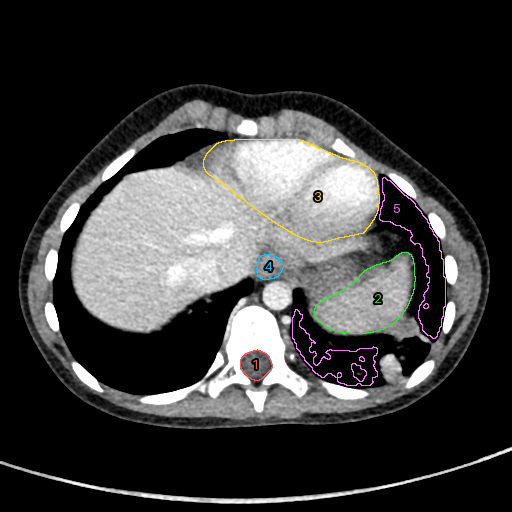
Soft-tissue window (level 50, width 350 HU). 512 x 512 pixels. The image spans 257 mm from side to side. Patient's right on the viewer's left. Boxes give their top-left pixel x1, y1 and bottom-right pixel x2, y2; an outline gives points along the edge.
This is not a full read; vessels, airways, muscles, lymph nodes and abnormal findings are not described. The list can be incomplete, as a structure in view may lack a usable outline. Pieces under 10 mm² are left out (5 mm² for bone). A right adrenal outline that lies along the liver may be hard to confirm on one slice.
Pediatric CT, axial slice, girl aged 9, with contrast.
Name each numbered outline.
1: spinal canal
2: spleen
3: heart
4: esophagus
5: left lung
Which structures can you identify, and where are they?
| Label | Position |
|---|---|
| Spinal canal | x1=240 y1=349 x2=272 y2=380 |
| Right lung | outline [113, 178, 117, 178, 116, 181, 99, 196, 77, 224, 65, 264, 65, 291, 69, 303, 79, 320, 100, 339, 125, 348, 150, 348, 162, 344, 182, 332, 183, 326, 197, 311, 201, 310, 208, 318, 219, 300, 245, 289, 227, 314, 219, 346, 209, 366, 196, 381, 183, 387, 136, 393, 109, 385, 78, 360, 62, 332, 54, 301, 54, 280, 62, 243, 83, 206]; outline [191, 130, 206, 130, 209, 132, 215, 132, 219, 136, 214, 141, 200, 145, 196, 149, 186, 153, 179, 159, 174, 159, 170, 163, 144, 167, 133, 171, 127, 171, 124, 169, 133, 158, 153, 142, 166, 136, 173, 136]; about 28.0 cm² on this slice |
| Left lung | outline [295, 309, 302, 314, 299, 325, 315, 342, 311, 343, 309, 350, 316, 353, 313, 358, 313, 362, 316, 365, 323, 356, 328, 359, 330, 357, 325, 352, 329, 349, 355, 351, 359, 348, 376, 347, 377, 353, 373, 357, 375, 361, 373, 365, 377, 371, 377, 376, 372, 378, 373, 382, 370, 385, 361, 385, 359, 383, 356, 385, 346, 385, 338, 382, 337, 378, 330, 373, 324, 377, 315, 373, 296, 348, 296, 344, 292, 338, 292, 317] with a hole [353, 363, 359, 365, 366, 372, 361, 381, 353, 375, 351, 368]; outline [383, 177, 390, 180, 415, 203, 439, 241, 445, 277, 445, 306, 441, 326, 435, 338, 422, 330, 418, 318, 419, 305, 424, 299, 423, 294, 429, 281, 426, 276, 428, 266, 422, 256, 422, 249, 418, 243, 414, 244, 410, 240, 412, 235, 409, 230, 379, 219, 384, 199]; about 15.7 cm² on this slice |
| Heart | outline [234, 139, 299, 139, 364, 164, 377, 179, 379, 203, 374, 219, 363, 233, 328, 241, 310, 241, 295, 235, 205, 171, 203, 159, 206, 153, 216, 143]; about 31.9 cm² on this slice |
| Esophagus | x1=256 y1=254 x2=283 y2=279; about 1.5 cm² on this slice |
| Liver | outline [163, 167, 186, 168, 207, 176, 254, 211, 306, 242, 327, 243, 366, 235, 370, 239, 370, 247, 345, 251, 311, 265, 288, 270, 278, 255, 265, 252, 257, 257, 254, 273, 201, 295, 155, 329, 138, 331, 108, 323, 93, 315, 76, 293, 72, 280, 76, 246, 89, 219, 117, 184, 133, 174]; about 62.9 cm² on this slice |
| Spleen | outline [401, 252, 408, 252, 413, 258, 415, 281, 409, 303, 395, 322, 378, 331, 349, 333, 330, 329, 316, 319, 313, 312, 319, 302, 350, 285, 367, 268, 388, 261]; about 13.0 cm² on this slice |
| Stomach | x1=302 y1=254 x2=360 y2=299; about 4.5 cm² on this slice |
| Skeleton | x1=45 y1=250 x2=57 y2=280; x1=45 y1=303 x2=58 y2=330; x1=60 y1=203 x2=79 y2=231; x1=72 y1=362 x2=101 y2=391; x1=102 y1=149 x2=134 y2=179; outline [198, 383, 199, 385, 189, 391, 184, 397, 168, 404, 151, 404, 143, 402, 141, 400, 142, 398, 147, 396, 173, 392, 176, 390, 193, 386]; outline [249, 306, 258, 306, 274, 317, 284, 345, 284, 361, 288, 368, 307, 385, 301, 396, 281, 383, 265, 384, 263, 382, 272, 369, 272, 361, 267, 353, 258, 349, 245, 352, 240, 359, 239, 368, 249, 383, 232, 382, 223, 387, 215, 397, 211, 396, 208, 390, 210, 383, 229, 361, 226, 345, 231, 331, 232, 317]; x1=208 y1=353 x2=223 y2=374; x1=237 y1=120 x2=257 y2=135; x1=246 y1=390 x2=266 y2=411; outline [325, 382, 346, 388, 361, 390, 365, 392, 366, 395, 355, 399, 339, 398, 333, 395, 324, 386, 323, 384]; x1=332 y1=139 x2=354 y2=157; x1=389 y1=173 x2=415 y2=197; x1=406 y1=360 x2=433 y2=387; x1=429 y1=213 x2=445 y2=237; x1=443 y1=302 x2=455 y2=332; x1=445 y1=256 x2=457 y2=283 |
| Outer skin contour | outline [189, 84, 209, 84, 250, 93, 307, 91, 333, 98, 356, 111, 428, 169, 465, 207, 481, 234, 487, 252, 487, 300, 465, 353, 433, 390, 399, 410, 360, 421, 191, 429, 138, 423, 106, 413, 75, 395, 52, 371, 30, 335, 19, 299, 20, 261, 30, 231, 66, 176, 119, 121, 148, 99] |